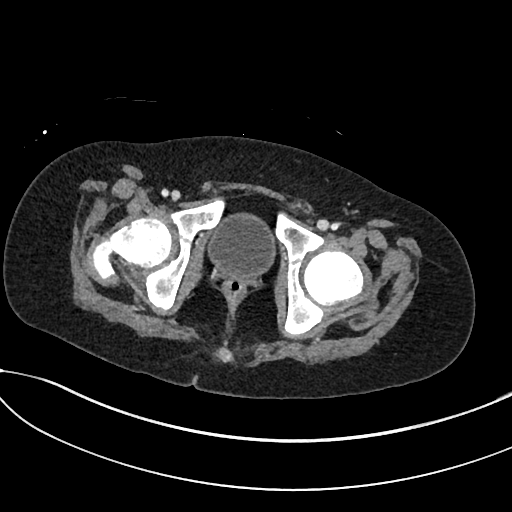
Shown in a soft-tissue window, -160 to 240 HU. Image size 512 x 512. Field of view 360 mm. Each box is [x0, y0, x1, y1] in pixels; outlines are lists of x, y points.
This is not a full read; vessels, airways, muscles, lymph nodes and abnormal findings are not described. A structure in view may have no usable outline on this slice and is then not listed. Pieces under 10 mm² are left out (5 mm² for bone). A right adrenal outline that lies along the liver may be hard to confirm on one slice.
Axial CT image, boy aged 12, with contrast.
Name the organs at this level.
Bladder, rectum, upper right femur and head of the left femur.
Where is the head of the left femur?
Outline 326,250 339,250 346,253 356,262 363,275 363,290 361,293 353,299 335,306 324,306 318,303 308,293 304,284 306,266 315,255.
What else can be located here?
- Bladder: outline 237,213 250,213 258,216 269,226 275,240 273,263 266,272 254,277 230,277 222,273 214,266 208,253 210,239 218,225 228,216
- Rectum: [222, 279, 246, 303]
- Upper right femur: outline 140,218 153,218 167,227 172,239 169,256 161,265 155,268 145,268 131,263 113,251 109,255 109,260 115,273 111,278 101,277 94,263 96,246 122,226
- Remaining bones: outline 217,200 223,203 219,220 209,229 198,230 191,239 188,261 172,305 167,309 156,306 148,297 147,278 150,274 175,260 180,253 180,239 182,237 172,215 176,212 199,207; outline 280,214 323,240 315,249 305,253 300,260 298,271 298,282 304,296 321,310 322,315 316,324 299,334 292,334 285,328 288,313 289,264 287,248 276,235 276,225
- Body surface (skin): outline 198,136 251,138 309,152 420,206 442,222 465,256 475,297 471,331 455,359 420,381 369,393 323,399 244,399 214,395 124,369 24,322 12,309 2,286 1,253 16,207 37,174 65,152 93,142 149,143